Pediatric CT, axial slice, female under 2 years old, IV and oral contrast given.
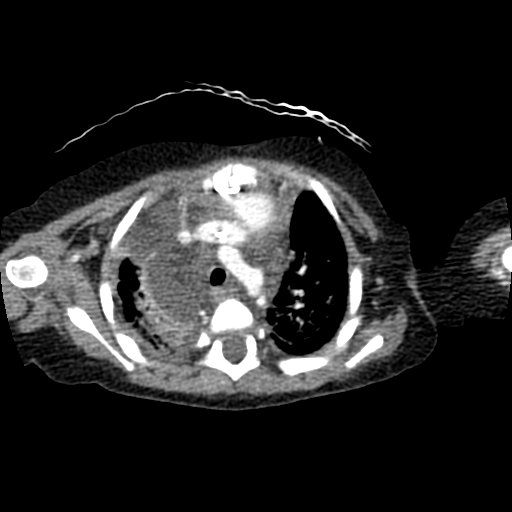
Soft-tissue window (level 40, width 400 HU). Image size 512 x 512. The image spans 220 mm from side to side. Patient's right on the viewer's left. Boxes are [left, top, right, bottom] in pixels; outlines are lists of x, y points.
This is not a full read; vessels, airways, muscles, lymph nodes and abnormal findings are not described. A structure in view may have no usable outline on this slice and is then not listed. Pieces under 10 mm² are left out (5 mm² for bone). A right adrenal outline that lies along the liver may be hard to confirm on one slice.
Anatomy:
Spinal canal: [221, 333, 246, 359]
Right lung: [116, 258, 145, 329]
Left lung: outline 306,191 319,199 342,238 347,256 347,299 343,317 333,335 317,349 292,354 281,349 272,337 268,313 293,258 289,228 294,204
Esophagus: [207, 283, 239, 306]
Skeleton: [6, 256, 47, 287]; outline 69,308 79,308 83,310 92,321 95,328 107,344 125,360 132,364 133,368 130,370 127,369 117,357 93,334 79,328 74,324 68,315; [100, 283, 113, 323]; outline 141,198 145,199 135,218 116,244 112,247 111,244 116,229 132,206; [116, 333, 145, 363]; [197, 332, 209, 346]; outline 248,336 251,336 255,341 255,358 259,363 254,368 246,371 237,379 233,379 224,371 211,367 204,363 212,348 213,343 216,340 219,340 221,343 223,357 231,364 237,365 244,359 247,354 246,339; [211, 299, 252, 331]; [212, 165, 256, 190]; [280, 357, 327, 375]; outline 310,180 314,180 320,183 327,192 337,215 337,218 330,211 314,189 311,187; [337, 318, 358, 347]; outline 377,335 382,337 382,344 375,350 365,355 354,365 348,367 346,363 357,354 372,338; [350, 269, 361, 313]; [502, 247, 511, 270]
Outer skin contour: outline 294,134 324,138 350,153 365,171 385,207 404,227 413,252 422,262 437,260 462,223 478,209 490,204 507,209 511,233 508,305 494,317 450,329 423,360 388,379 330,395 247,410 192,407 123,395 94,385 63,383 43,373 23,356 1,305 4,301 0,282 2,219 58,181 137,145 168,140 237,144